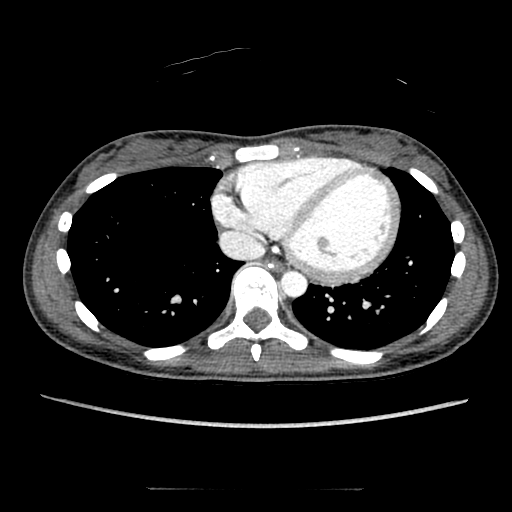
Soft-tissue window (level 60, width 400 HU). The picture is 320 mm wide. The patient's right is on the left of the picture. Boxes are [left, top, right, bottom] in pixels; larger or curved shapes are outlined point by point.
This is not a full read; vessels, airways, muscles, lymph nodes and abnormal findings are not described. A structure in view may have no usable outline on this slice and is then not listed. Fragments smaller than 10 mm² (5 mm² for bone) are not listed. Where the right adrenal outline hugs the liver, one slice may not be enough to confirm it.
CT, axial slice, girl, 15 years old, IV and oral contrast given.
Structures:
[{"structure": "right lung", "location": ["outline 174,163 208,164 221,170 221,179 211,197 218,241 225,254 242,264 233,277 228,303 210,328 183,343 141,347 107,331 76,296 69,278 70,258 65,248 65,237 74,212 90,194 125,173"]},
{"structure": "right breast", "location": ["outline 149,131 183,132 205,142 201,147 191,152 152,155 116,163 97,172 72,189 82,164 92,153 125,136"]},
{"structure": "heart", "location": ["outline 303,157 338,157 361,162 384,174 397,192 399,220 393,243 384,259 357,281 344,284 315,281 299,271 275,243 238,229 221,227 214,220 212,194 228,172 259,161"]},
{"structure": "spinal canal", "location": ["[244, 307, 270, 330]"]},
{"structure": "esophagus", "location": ["[262, 256, 284, 273]"]},
{"structure": "left lung", "location": ["outline 390,168 408,174 421,185 433,197 449,223 453,258 447,281 424,321 408,333 375,345 329,341 306,327 296,316 292,304 311,285 319,286 328,302 325,308 325,320 328,322 336,310 332,293 336,288 362,286 379,272 394,248 402,217 400,195 387,173 with a hole 363,297 374,306 363,310 360,305 with a hole 381,303 386,307 377,316 373,308"]},
{"structure": "left breast", "location": ["outline 346,126 389,128 420,142 434,152 450,170 459,187 460,199 458,201 452,197 428,173 395,155 315,141 305,137 325,128"]},
{"structure": "skeleton", "location": ["[56, 249, 69, 272]", "[58, 212, 71, 231]", "outline 78,302 80,302 96,319 96,329 92,329 89,327 79,317 76,312 76,303", "outline 106,174 113,174 115,177 113,180 95,191 87,191 87,187 93,181", "[145, 346, 183, 359]", "outline 251,265 265,270 277,284 277,316 284,327 297,332 306,339 307,343 302,349 295,349 277,337 235,337 218,348 214,349 209,346 209,337 233,321 236,314 236,301 233,294 234,279 242,269 with a hole 254,306 264,309 271,316 269,324 256,334 243,321 245,314", "[236, 146, 277, 161]", "[251, 344, 260, 359]", "[332, 349, 381, 364]", "outline 412,169 416,169 425,174 434,183 437,190 433,192 421,184 412,175", "outline 443,299 446,300 446,306 443,314 430,328 424,330 427,324 428,317", "[452, 221, 463, 241]", "[452, 253, 465, 276]"]},
{"structure": "outer skin contour", "location": ["outline 318,124 375,126 410,136 435,152 472,203 493,246 498,288 486,320 461,348 433,365 386,379 316,384 216,380 185,383 137,377 93,363 59,345 37,323 28,307 22,281 28,240 57,188 98,148 118,138 151,130 199,130 257,136"]}]